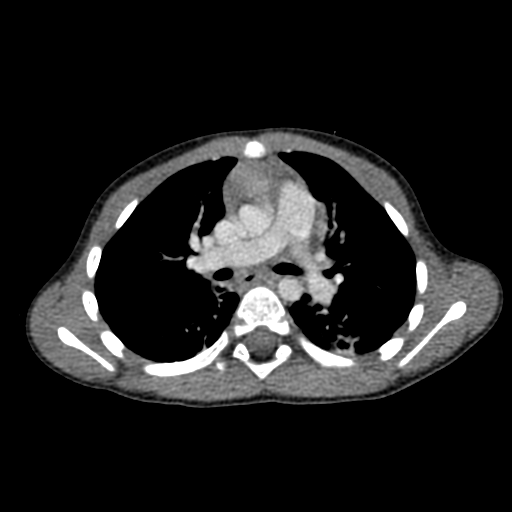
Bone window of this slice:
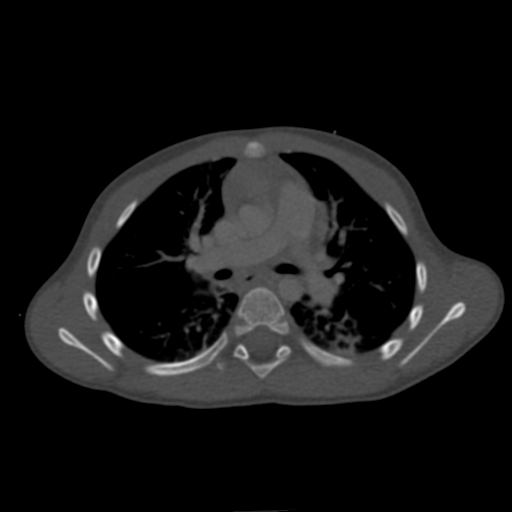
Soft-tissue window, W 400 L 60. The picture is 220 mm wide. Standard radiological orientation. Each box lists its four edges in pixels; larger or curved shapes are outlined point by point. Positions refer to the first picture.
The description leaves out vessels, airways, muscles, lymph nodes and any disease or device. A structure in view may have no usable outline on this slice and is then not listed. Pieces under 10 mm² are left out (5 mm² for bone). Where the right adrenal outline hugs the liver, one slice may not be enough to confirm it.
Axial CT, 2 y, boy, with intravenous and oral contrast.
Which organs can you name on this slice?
Right lung, thymus, esophagus, vertebral canal and left lung.
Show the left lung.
Outline (292, 152) (326, 158) (346, 172) (384, 210) (413, 254) (415, 289) (411, 307) (389, 337) (373, 349) (358, 350) (356, 345) (361, 336) (339, 331) (326, 346) (319, 345) (304, 332) (291, 313) (291, 308) (301, 302) (309, 308) (318, 307) (314, 312) (316, 316) (327, 316) (344, 282) (344, 269) (351, 263) (340, 262) (327, 253) (326, 244) (338, 228) (336, 203) (333, 201) (328, 208) (314, 195) (304, 177) (281, 157).
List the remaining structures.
- Right lung: outline (226, 157) (233, 158) (235, 162) (221, 185) (223, 214) (203, 235) (198, 233) (199, 219) (193, 223) (187, 241) (191, 252) (185, 258) (185, 267) (209, 283) (219, 302) (223, 294) (233, 293) (237, 296) (237, 304) (218, 337) (209, 345) (204, 343) (190, 357) (173, 361) (144, 357) (120, 339) (100, 311) (95, 280) (102, 252) (140, 203) (169, 177) (195, 164); left=215, top=268, right=231, bottom=279
- Thymus: left=223, top=156, right=298, bottom=207
- Esophagus: left=237, top=269, right=272, bottom=291
- Vertebral canal: left=248, top=330, right=275, bottom=357
- Bone: outline (60, 327) (64, 327) (68, 330) (84, 345) (109, 363) (113, 369) (109, 370) (89, 354) (76, 347) (64, 343) (58, 335) (58, 328); left=82, top=291, right=97, bottom=320; left=86, top=247, right=100, bottom=277; left=101, top=331, right=123, bottom=357; left=116, top=200, right=137, bottom=227; outline (224, 332) (227, 335) (226, 344) (208, 364) (202, 367) (187, 373) (169, 376) (154, 375) (147, 372) (145, 369) (146, 366) (150, 364) (182, 362) (193, 358) (204, 350) (211, 347) (221, 337); left=217, top=364, right=222, bottom=369; outline (239, 344) (242, 344) (247, 350) (247, 361) (255, 365) (266, 364) (276, 360) (276, 352) (281, 345) (286, 345) (289, 347) (290, 352) (282, 362) (274, 367) (264, 377) (261, 378) (243, 360) (236, 357) (233, 354) (236, 347); left=235, top=287, right=288, bottom=335; left=244, top=141, right=263, bottom=156; outline (302, 340) (331, 354) (347, 358) (351, 360) (352, 363) (350, 365) (345, 366) (323, 365) (304, 348) (302, 345); left=379, top=338, right=403, bottom=360; left=385, top=203, right=407, bottom=234; outline (458, 301) (462, 301) (465, 304) (465, 311) (462, 315) (456, 319) (450, 320) (440, 327) (406, 363) (400, 365) (400, 362) (441, 321) (451, 306); left=409, top=304, right=423, bottom=330; left=416, top=262, right=427, bottom=292
- Body surface (skin): outline (270, 127) (307, 129) (339, 136) (371, 150) (391, 164) (411, 187) (436, 236) (452, 250) (485, 266) (496, 277) (502, 300) (490, 329) (454, 361) (400, 391) (375, 399) (340, 403) (262, 403) (223, 407) (151, 403) (82, 385) (47, 366) (29, 342) (26, 331) (28, 310) (38, 291) (71, 251) (104, 190) (137, 163) (181, 142) (209, 134)